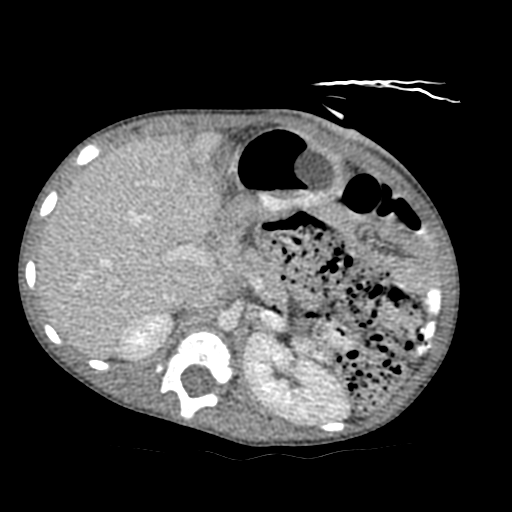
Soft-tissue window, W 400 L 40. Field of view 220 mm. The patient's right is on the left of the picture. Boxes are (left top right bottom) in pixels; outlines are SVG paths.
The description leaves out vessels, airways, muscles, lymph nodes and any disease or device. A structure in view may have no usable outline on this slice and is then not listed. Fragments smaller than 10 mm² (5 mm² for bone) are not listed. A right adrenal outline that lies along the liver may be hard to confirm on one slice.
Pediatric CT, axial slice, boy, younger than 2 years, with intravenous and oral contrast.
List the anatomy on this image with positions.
- Spinal canal: outline M193 365L204 366L208 370L213 380L212 388L208 392L195 396H192L188 393L182 382L181 377L183 372Z
- Liver: outline M207 131L223 134L205 162L215 174L222 194L210 218L211 233L202 247L192 242L180 243L160 257L162 260L194 263L212 273L217 285L215 299L200 309L173 311L156 308L135 315L119 330L114 349L108 357H95L74 349L48 319L37 288L40 242L61 198L83 170L116 148L159 136Z
- Stomach: outline M273 126L295 128L343 159L345 178L333 200L273 214L265 212L232 185V163L242 144Z
- Pancreas: outline M246 250H250L258 254L267 263L273 272L279 277L287 297V305L285 308L283 309L271 302L268 299L257 278L242 267L238 260Z
- Duodenum: outline M236 194H240L252 201L258 208V215L256 220L247 225L242 231L243 249L241 253L234 259L223 261L214 256L210 246V237L214 231L213 218L216 212Z
- Small intestine: outline M247 303L286 315L288 319L287 333L295 338L309 339L313 335L314 325L317 322L325 321L329 324L333 319L358 335L362 340V346L350 343L338 348L331 356L328 369L304 355L295 356L285 343L270 332L258 328L244 327Z; outline M348 162L375 174L402 194L420 216L429 236L438 273L440 310L429 351L417 363L411 360L419 346L416 330L430 317L427 296L403 285L389 268L360 259L350 236L331 219L313 210L338 198L347 178Z
- Large intestine: outline M302 210L325 218L342 231L349 238L360 262L388 270L402 286L424 295L427 301L428 317L415 329L417 347L406 362L409 371L401 387L383 406L358 420L353 419L349 398L331 371V362L342 348H363L362 337L332 317L329 321H315L310 337L291 334L288 292L283 280L253 244L261 222Z
- Right kidney: outline M155 311L166 312L173 318L172 330L162 347L156 353L141 361L128 362L119 358L117 356L118 342L127 324L141 315Z
- Left kidney: outline M255 331L269 334L294 358L303 357L324 368L343 390L350 415L303 427L267 408L250 389L243 372L246 343Z
- Bones: (26 261 35 287); (40 192 57 216); (45 325 59 342); (77 145 98 164); (90 361 106 369); outline M199 332L212 333L226 347L229 354L227 366L231 370V374L222 383L214 377L207 366L200 363L189 364L180 374L182 387L187 395L190 398H198L213 394L217 400L214 405L202 406L190 417H185L181 414V404L177 392L172 389L163 392L161 389L169 363L179 352L180 345L188 336Z; (325 423 342 430)
- Skin surface: outline M264 109L311 114L359 133L390 154L430 200L455 257L458 278L455 324L447 350L434 373L415 398L392 419L370 431L338 441L310 445H255L117 403L83 383L53 359L32 330L20 295L19 259L28 219L49 178L79 144L113 124L143 114L170 110Z